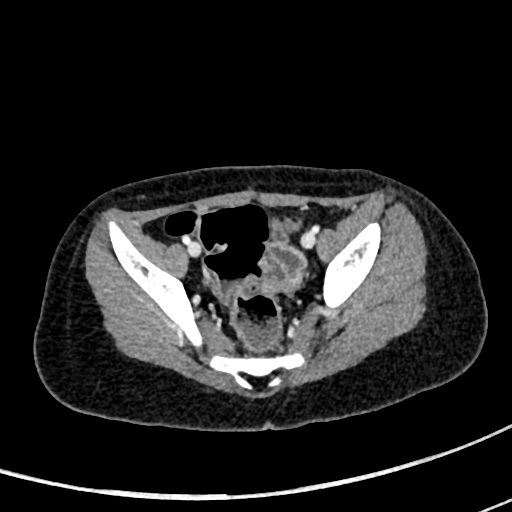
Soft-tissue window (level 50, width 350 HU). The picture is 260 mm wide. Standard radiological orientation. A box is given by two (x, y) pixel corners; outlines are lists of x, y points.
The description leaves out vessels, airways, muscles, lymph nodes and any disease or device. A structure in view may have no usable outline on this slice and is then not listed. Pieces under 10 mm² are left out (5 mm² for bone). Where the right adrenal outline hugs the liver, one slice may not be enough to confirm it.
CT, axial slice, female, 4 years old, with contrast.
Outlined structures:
[{"structure": "small bowel", "location": ["outline (275, 215) (291, 215) (302, 220) (301, 229) (290, 234) (289, 241) (303, 252) (307, 260) (308, 265) (303, 281) (295, 292) (281, 291) (277, 293) (276, 288) (265, 280) (259, 283) (258, 292) (246, 291) (249, 285) (264, 274) (260, 262) (264, 259) (268, 249) (267, 243) (271, 239) (271, 219)"], "area": "area 7.0 cm²"},
{"structure": "large bowel", "location": ["outline (243, 203) (257, 204) (266, 211) (269, 239) (258, 263) (261, 275) (245, 288) (232, 292) (224, 304) (211, 273) (202, 262) (206, 252) (198, 238) (193, 233) (180, 237) (167, 236) (163, 224) (170, 214) (177, 211) (191, 209) (204, 213)"], "area": "area 15.4 cm²"},
{"structure": "rectum", "location": ["outline (237, 292) (267, 295) (275, 302) (283, 324) (283, 333) (278, 344) (270, 351) (251, 351) (238, 337) (229, 317) (230, 300) (232, 295)"], "area": "area 6.8 cm²"},
{"structure": "uterus with cervix", "location": ["(261, 282)-(275, 295)"]},
{"structure": "bone", "location": ["outline (111, 222) (120, 229) (149, 262) (181, 283) (201, 337) (201, 342) (198, 345) (192, 342) (186, 333) (124, 269) (111, 241)", "outline (294, 354) (299, 354) (303, 359) (303, 362) (295, 367) (287, 368) (281, 365) (262, 375) (255, 375) (242, 370) (238, 370) (236, 374) (250, 387) (244, 387) (231, 373) (216, 369) (210, 364) (215, 356) (234, 359) (274, 359)", "(270, 379)-(279, 385)", "outline (371, 223) (376, 223) (380, 232) (379, 245) (373, 263) (359, 285) (339, 305) (330, 307) (324, 299) (326, 270) (330, 262)"]},
{"structure": "body surface (skin)", "location": ["outline (232, 165) (364, 169) (397, 180) (427, 197) (461, 235) (479, 272) (487, 307) (487, 330) (472, 365) (445, 385) (379, 411) (282, 431) (215, 433) (147, 427) (80, 413) (58, 401) (38, 374) (34, 360) (34, 333) (50, 263) (70, 223) (92, 200) (118, 186) (185, 170)"]}]